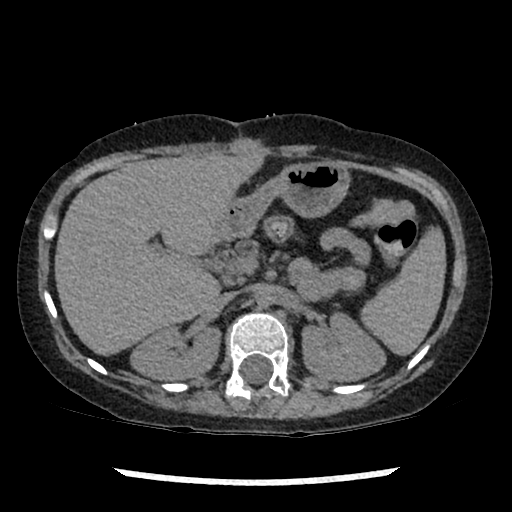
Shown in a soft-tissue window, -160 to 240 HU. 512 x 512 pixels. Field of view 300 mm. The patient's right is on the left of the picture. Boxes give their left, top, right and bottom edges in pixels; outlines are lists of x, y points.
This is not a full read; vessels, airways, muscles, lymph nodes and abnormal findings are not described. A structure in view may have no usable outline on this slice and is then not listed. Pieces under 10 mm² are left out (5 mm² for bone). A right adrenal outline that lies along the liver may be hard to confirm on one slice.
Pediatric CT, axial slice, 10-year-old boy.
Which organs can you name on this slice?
Spinal canal, liver, spleen, stomach, pancreas, duodenum, small intestine, large intestine, right kidney and left kidney.
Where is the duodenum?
At left=210, top=236, right=218, bottom=245.
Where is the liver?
Outline (236, 154) (258, 154) (263, 160) (239, 184) (233, 197) (215, 218) (204, 252) (191, 255) (175, 251) (165, 244) (158, 231) (146, 240) (151, 246) (182, 258) (214, 277) (220, 285) (217, 295) (193, 317) (159, 327) (121, 351) (101, 354) (91, 349) (68, 321) (56, 283) (58, 237) (75, 197) (96, 179) (129, 164); about 90.0 cm² on this slice.
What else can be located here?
Spinal canal: left=242, top=355, right=272, bottom=383
Spleen: outline (432, 225) (441, 230) (445, 248) (441, 297) (422, 340) (410, 353) (399, 355) (364, 327) (359, 317) (360, 309) (382, 283) (397, 276) (423, 230); about 21.8 cm² on this slice
Stomach: outline (302, 162) (335, 162) (347, 169) (347, 191) (333, 209) (320, 216) (304, 217) (295, 212) (281, 196) (276, 195) (248, 237) (228, 241) (214, 233) (219, 215) (232, 200) (249, 195) (287, 165); about 18.3 cm² on this slice
Pancreas: left=219, top=239, right=263, bottom=265; left=329, top=302, right=341, bottom=310; left=341, top=293, right=354, bottom=301; about 3.3 cm² on this slice
Small intestine: outline (335, 226) (345, 228) (364, 240) (371, 248) (372, 260) (365, 269) (366, 280) (358, 291) (338, 289) (330, 297) (311, 301) (303, 297) (289, 282) (286, 270) (293, 259) (302, 256) (322, 270) (351, 265) (352, 256) (346, 248) (336, 246) (326, 251) (320, 244) (320, 234); outline (378, 197) (388, 197) (395, 200) (408, 200) (414, 206) (416, 215) (414, 217) (408, 215) (392, 222) (383, 222) (372, 226) (364, 226) (360, 228) (351, 226) (349, 224) (350, 220) (354, 216) (368, 210) (371, 207) (371, 201) (374, 198); about 16.7 cm² on this slice
Large intestine: left=261, top=213, right=308, bottom=244; left=374, top=217, right=417, bottom=268; about 8.7 cm² on this slice
Right kidney: outline (172, 325) (178, 329) (182, 340) (188, 346) (192, 345) (193, 337) (204, 328) (209, 326) (218, 328) (221, 337) (213, 365) (204, 373) (180, 380) (155, 379) (138, 372) (130, 363) (133, 350) (156, 331); about 12.7 cm² on this slice
Left kidney: outline (333, 311) (346, 314) (380, 346) (386, 360) (379, 370) (356, 380) (332, 381) (315, 375) (306, 367) (301, 350) (302, 329) (309, 324) (327, 329); about 14.6 cm² on this slice
Skeleton: left=44, top=229, right=53, bottom=237; left=44, top=293, right=56, bottom=316; left=88, top=359, right=106, bottom=373; left=163, top=383, right=186, bottom=391; outline (251, 314) (271, 316) (283, 327) (287, 342) (285, 379) (289, 385) (286, 394) (282, 394) (269, 386) (273, 374) (273, 364) (267, 356) (260, 352) (248, 354) (237, 368) (238, 375) (243, 382) (242, 388) (249, 391) (249, 398) (229, 395) (226, 392) (228, 381) (234, 370) (230, 345) (233, 327) (240, 319); left=335, top=385, right=363, bottom=394; outline (426, 346) (427, 349) (422, 357) (409, 368) (409, 363)
Outer skin contour: outline (294, 113) (330, 118) (414, 144) (439, 159) (470, 197) (487, 239) (491, 262) (491, 302) (481, 341) (449, 386) (418, 413) (388, 423) (323, 434) (223, 435) (128, 423) (92, 405) (58, 381) (38, 359) (26, 338) (16, 288) (24, 223) (47, 180) (95, 140) (146, 120) (179, 114) (248, 120)